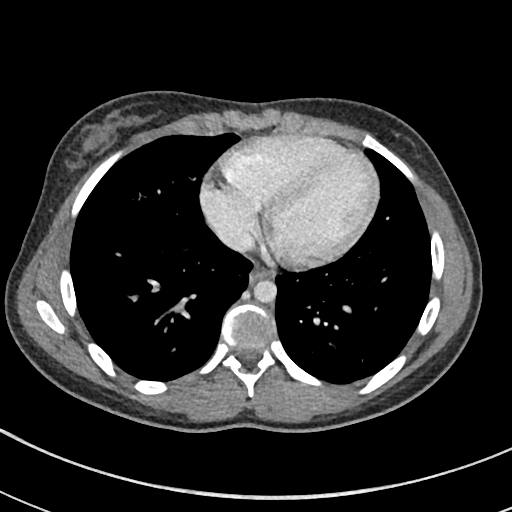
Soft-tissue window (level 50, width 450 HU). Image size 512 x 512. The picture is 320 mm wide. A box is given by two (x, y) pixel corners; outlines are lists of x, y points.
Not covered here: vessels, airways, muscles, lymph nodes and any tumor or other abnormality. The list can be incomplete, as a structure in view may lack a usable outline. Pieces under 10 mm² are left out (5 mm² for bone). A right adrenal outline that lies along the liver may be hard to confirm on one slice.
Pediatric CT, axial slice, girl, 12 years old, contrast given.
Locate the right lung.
Outline (223, 134) (234, 134) (237, 140) (222, 150) (203, 172) (197, 201) (203, 223) (215, 237) (251, 263) (247, 284) (222, 315) (217, 342) (198, 367) (164, 381) (137, 377) (124, 370) (96, 342) (80, 314) (70, 270) (78, 215) (106, 173) (135, 150) (167, 136) (213, 138) with a hole (138, 190) (148, 197) (146, 199) (142, 198) (137, 202) with a hole (147, 277) (161, 283) (162, 288) (156, 294) (149, 292) (151, 287) (145, 280) with a hole (192, 291) (198, 296) (186, 305) (192, 316) (189, 321) (178, 316) (170, 324) (170, 317) (166, 316) (156, 326) (153, 324) (157, 316) with a hole (127, 293) (138, 293) (141, 297) (133, 304) (125, 296); about 115.1 cm² on this slice.
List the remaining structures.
- Right breast: outline (148, 99) (155, 100) (161, 108) (161, 113) (155, 119) (138, 126) (124, 128) (122, 137) (87, 166) (78, 170) (66, 168) (63, 162) (64, 149) (81, 127) (99, 121) (113, 108); about 12.0 cm² on this slice
- Heart: outline (280, 132) (316, 134) (351, 142) (363, 152) (379, 181) (379, 199) (369, 223) (353, 245) (330, 263) (291, 270) (254, 260) (224, 243) (203, 215) (199, 194) (209, 168) (238, 142) (251, 136); about 76.0 cm² on this slice
- Spinal canal: outline (245, 348) (257, 350) (260, 354) (259, 361) (252, 367) (247, 367) (243, 365) (238, 359) (238, 353) (240, 350)
- Esophagus: outline (257, 265) (273, 271) (275, 273) (274, 279) (273, 281) (261, 279) (252, 287) (250, 287) (249, 275) (252, 269); about 1.4 cm² on this slice
- Left lung: outline (368, 151) (382, 156) (413, 187) (429, 236) (429, 290) (415, 328) (388, 363) (364, 377) (347, 383) (333, 383) (309, 373) (286, 352) (276, 323) (276, 278) (283, 274) (309, 272) (336, 262) (364, 235) (382, 198) (382, 182) with a hole (343, 303) (352, 307) (350, 314) (341, 310) with a hole (318, 309) (320, 317) (328, 322) (326, 328) (311, 322); about 75.9 cm² on this slice
- Left breast: outline (389, 127) (397, 128) (410, 135) (422, 150) (428, 164) (422, 165) (410, 157) (391, 135) (388, 130); about 2.5 cm² on this slice
- Skeleton: outline (38, 301) (43, 301) (49, 305) (60, 323) (64, 327) (62, 333) (59, 333) (50, 327) (42, 319) (36, 305); outline (64, 271) (67, 272) (71, 278) (71, 283) (75, 296) (75, 308) (72, 315) (65, 308) (60, 290) (60, 279); outline (118, 153) (120, 153) (118, 157) (94, 185) (77, 212) (73, 214) (72, 207) (83, 185) (100, 165); outline (89, 344) (95, 344) (109, 357) (114, 375) (112, 376) (108, 374) (95, 362) (89, 352); outline (140, 381) (161, 382) (166, 388) (162, 392) (156, 394) (145, 394) (135, 387) (136, 384); outline (219, 344) (225, 344) (228, 349) (227, 351) (211, 370) (206, 373) (201, 373) (201, 370) (216, 354); outline (245, 304) (253, 305) (260, 308) (263, 310) (265, 315) (264, 316) (260, 313) (251, 310) (240, 312) (236, 315) (233, 318) (234, 322) (231, 333) (231, 336) (235, 344) (230, 345) (224, 339) (222, 333) (224, 320) (231, 310) (235, 307); outline (266, 350) (274, 362) (267, 366) (254, 382) (253, 395) (250, 396) (248, 394) (248, 389) (244, 382) (229, 366) (224, 365) (223, 362) (231, 355) (240, 363) (240, 366) (238, 368) (239, 372) (244, 374) (257, 374) (261, 369) (258, 366) (258, 363) (262, 359) (263, 354); outline (273, 341) (278, 341) (286, 355) (299, 368) (315, 378) (319, 382) (319, 384) (308, 384) (293, 377) (288, 372) (285, 365) (272, 350) (271, 344); outline (401, 356) (405, 357) (404, 362) (393, 376) (380, 386) (367, 393) (360, 392) (378, 372); outline (367, 135) (399, 159) (410, 171) (412, 177) (410, 178) (406, 175) (382, 154) (373, 148) (365, 145) (363, 142); outline (434, 298) (437, 298) (439, 301) (438, 314) (432, 326) (426, 333) (423, 334) (418, 329) (419, 323) (426, 306); outline (435, 232) (437, 233) (442, 242) (444, 251) (444, 267) (439, 278) (435, 276) (432, 265) (431, 241)
- Outer skin contour: outline (151, 90) (178, 91) (242, 102) (340, 98) (385, 110) (411, 127) (434, 153) (455, 190) (473, 230) (481, 262) (482, 297) (477, 319) (465, 346) (448, 369) (422, 393) (387, 413) (342, 427) (304, 433) (253, 427) (191, 433) (154, 427) (90, 405) (46, 378) (14, 340) (2, 310) (1, 298) (36, 208) (48, 163) (63, 136) (89, 111) (114, 98)